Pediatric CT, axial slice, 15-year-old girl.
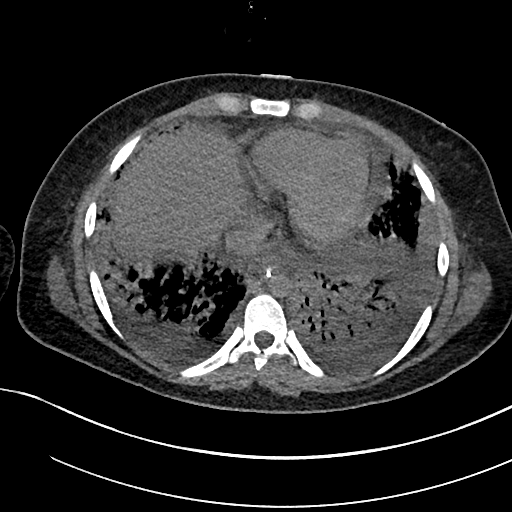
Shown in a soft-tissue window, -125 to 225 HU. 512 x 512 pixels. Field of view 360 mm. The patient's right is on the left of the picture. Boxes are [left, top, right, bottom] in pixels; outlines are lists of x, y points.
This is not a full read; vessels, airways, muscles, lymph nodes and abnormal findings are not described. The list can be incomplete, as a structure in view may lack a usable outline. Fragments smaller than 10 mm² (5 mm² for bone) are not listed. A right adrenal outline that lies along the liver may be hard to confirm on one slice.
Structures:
Liver: outline 187,128 214,132 232,144 243,179 243,206 220,239 206,249 165,258 126,257 118,251 115,240 115,202 120,182 131,164 150,145 172,132
Right lung: outline 239,286 242,287 244,290 243,296 236,302 235,306 228,313 227,318 223,322 223,326 220,330 214,335 205,335 201,333 201,328 210,321 210,317 216,310 216,303 214,299 217,296 220,296 225,291 226,292 229,288 236,288
Heart: outline 278,120 346,126 371,144 377,160 375,191 363,222 347,241 327,249 305,247 290,229 283,210 260,201 251,190 242,166 244,143 258,128
Vertebral canal: [254, 331, 273, 347]
Esophagus: [258, 263, 278, 282]
Left lung: outline 407,180 419,193 418,205 414,207 412,216 413,229 415,234 414,237 411,239 409,237 404,238 394,230 394,223 390,215 391,209 388,206 395,203 398,200 397,198 402,194 400,188
Bone: [84, 203, 95, 235]; outline 92,272 95,273 99,280 111,314 112,323 120,334 118,334 109,324 95,300 90,283 90,274; outline 137,137 138,139 128,156 116,169 112,171 110,167 117,153 126,144; outline 262,295 271,297 279,305 286,330 293,331 307,356 322,374 316,376 297,362 294,364 293,359 287,353 273,353 257,369 254,361 257,354 248,350 239,353 235,361 228,359 211,371 196,376 183,375 182,372 216,353 237,327 244,329 248,304 with a hole 261,329 274,335 274,342 262,354 253,340 253,335 with a hole 243,335 244,340 229,357 229,351; [217, 95, 239, 111]; [251, 99, 288, 115]; [298, 104, 319, 118]; outline 428,307 431,310 431,315 429,322 419,339 395,363 384,371 377,373 382,367 391,361 398,354 408,340 422,314; outline 414,165 416,165 424,173 431,183 434,194 433,200 431,200 426,195 421,186 415,172; [437, 244, 448, 274]
Body surface (skin): outline 224,72 302,78 360,88 420,110 466,138 485,161 501,208 510,222 510,327 474,361 430,387 385,403 344,411 295,415 224,411 169,399 67,357 31,337 20,324 14,295 11,292 0,294 1,228 15,237 22,232 32,201 48,171 66,145 103,110 156,84